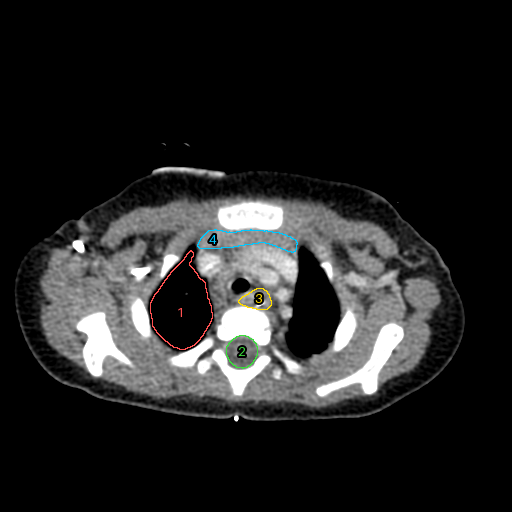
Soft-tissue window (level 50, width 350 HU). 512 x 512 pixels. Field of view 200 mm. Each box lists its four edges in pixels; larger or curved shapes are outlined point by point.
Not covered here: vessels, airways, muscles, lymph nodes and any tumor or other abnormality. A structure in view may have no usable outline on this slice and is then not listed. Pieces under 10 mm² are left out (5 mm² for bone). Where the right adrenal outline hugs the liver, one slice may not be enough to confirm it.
Pediatric CT, axial slice, boy, younger than 2 years, with intravenous and bladder contrast.
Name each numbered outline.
1: right lung
2: spinal canal
3: esophagus
4: thymus
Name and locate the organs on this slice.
Spinal canal at left=226, top=335, right=257, bottom=368. The right lung is at outline (190, 250) (193, 256) (189, 264) (205, 282) (212, 318) (203, 335) (194, 345) (179, 349) (165, 341) (152, 326) (150, 302) (170, 272). Left lung: outline (302, 248) (310, 252) (317, 261) (333, 289) (339, 306) (339, 318) (331, 340) (321, 351) (306, 357) (296, 355) (286, 341) (298, 281) (299, 252). The thymus is at left=197, top=229, right=297, bottom=252. The esophagus is at left=238, top=288, right=271, bottom=309. Bones at outline (97, 312) (102, 312) (105, 315) (104, 319) (114, 345) (130, 362) (128, 364) (125, 363) (108, 354) (102, 360) (102, 372) (99, 375) (94, 375) (88, 369) (83, 356) (83, 348) (88, 336) (85, 332) (79, 330) (77, 325) (83, 318); left=131, top=299, right=149, bottom=336; left=161, top=254, right=177, bottom=275; left=171, top=339, right=212, bottom=366; left=198, top=360, right=209, bottom=373; outline (217, 349) (220, 349) (223, 352) (226, 357) (227, 364) (231, 368) (236, 370) (245, 370) (251, 367) (256, 360) (262, 355) (266, 355) (270, 359) (263, 368) (248, 381) (241, 394) (236, 394) (234, 393) (227, 376) (222, 371) (218, 363) (212, 358) (213, 353); left=218, top=202, right=282, bottom=229; left=218, top=306, right=270, bottom=345; outline (275, 350) (283, 357) (295, 362) (300, 367) (299, 371) (297, 373) (289, 371) (283, 360) (274, 352); outline (391, 323) (394, 323) (402, 329) (403, 336) (377, 373) (377, 382) (374, 391) (366, 393) (363, 390) (362, 384) (358, 381) (334, 389) (322, 396) (317, 393) (316, 390) (319, 387) (342, 380) (361, 369) (371, 357) (380, 330) (385, 325); left=323, top=263, right=331, bottom=276; left=334, top=310, right=355, bottom=350. Skin surface at outline (172, 166) (284, 170) (356, 184) (385, 199) (438, 252) (457, 289) (462, 306) (462, 333) (449, 362) (421, 388) (377, 412) (319, 420) (248, 420) (172, 414) (101, 399) (54, 378) (33, 355) (19, 323) (15, 280) (22, 259) (40, 239) (64, 223) (140, 177).